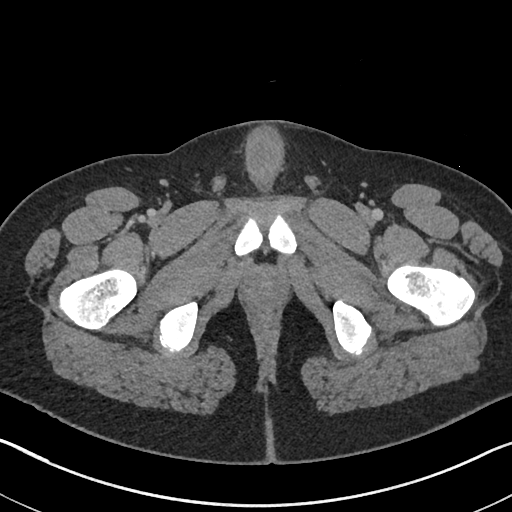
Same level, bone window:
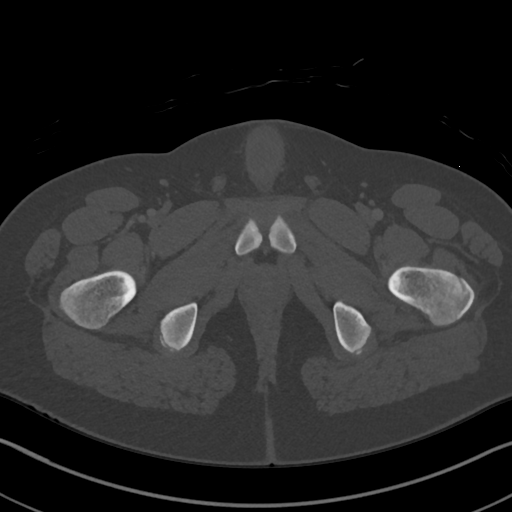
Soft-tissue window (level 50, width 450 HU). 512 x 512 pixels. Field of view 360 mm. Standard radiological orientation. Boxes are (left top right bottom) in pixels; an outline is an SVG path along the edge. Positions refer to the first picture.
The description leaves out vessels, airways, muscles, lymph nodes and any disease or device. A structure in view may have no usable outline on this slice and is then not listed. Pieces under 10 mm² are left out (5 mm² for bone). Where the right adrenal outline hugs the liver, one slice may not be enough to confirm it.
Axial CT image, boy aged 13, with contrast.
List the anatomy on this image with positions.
- Rectum: (256 311 276 328)
- Prostate: (243 264 287 309)
- Right proximal femur: outline M110 269L125 270L134 277L137 283L135 296L104 327L95 330L80 327L61 311L58 304L60 291L78 279Z
- Left proximal femur: outline M401 265L442 268L464 278L475 293L472 305L457 322L444 327L432 325L422 311L397 299L389 292L387 279L391 272Z
- Other bones: (160 302 197 350); (234 219 261 255); (268 216 295 253); (333 301 370 353)
- Skin surface: outline M257 120L294 122L362 148L411 154L438 162L474 178L510 205L509 399L436 433L374 453L304 465L235 467L178 461L119 447L76 431L0 393L1 221L42 185L88 164L128 154H161L207 132Z